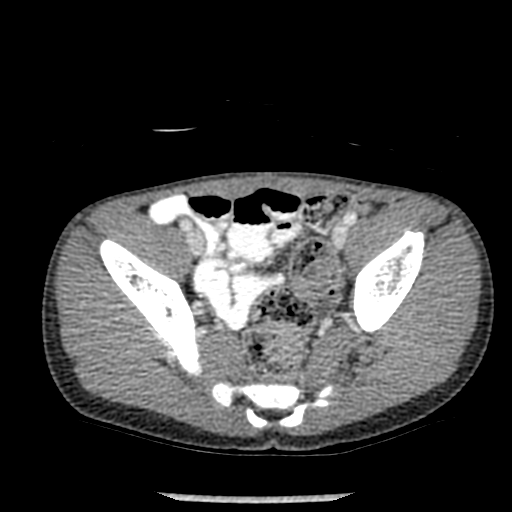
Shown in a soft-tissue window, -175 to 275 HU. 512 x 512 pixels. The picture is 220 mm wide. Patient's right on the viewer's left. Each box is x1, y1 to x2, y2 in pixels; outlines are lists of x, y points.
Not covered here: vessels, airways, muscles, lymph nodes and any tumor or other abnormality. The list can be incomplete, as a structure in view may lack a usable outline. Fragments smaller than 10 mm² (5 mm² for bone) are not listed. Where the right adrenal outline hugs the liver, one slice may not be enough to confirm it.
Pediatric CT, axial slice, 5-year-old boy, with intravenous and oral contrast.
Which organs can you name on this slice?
Small intestine and large intestine.
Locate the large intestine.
Outline [315, 192, 342, 193, 370, 202, 373, 207, 367, 215, 359, 215, 348, 208, 333, 224, 329, 236, 345, 265, 345, 288, 336, 312, 315, 331, 297, 377, 288, 382, 258, 381, 246, 366, 240, 334, 251, 321, 251, 309, 256, 299, 286, 281, 286, 262, 291, 250, 313, 232, 302, 223, 300, 210, 303, 198]; 20.9 cm².
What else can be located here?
Small intestine: outline [257, 185, 300, 193, 297, 218, 305, 231, 259, 270, 261, 273, 281, 272, 284, 279, 255, 297, 246, 324, 233, 331, 222, 323, 194, 289, 194, 272, 206, 248, 198, 226, 185, 215, 167, 225, 158, 224, 149, 217, 148, 209, 154, 202, 177, 194, 223, 192]; 22.1 cm²
Bones: outline [107, 239, 177, 283, 191, 311, 197, 334, 194, 342, 198, 353, 198, 371, 189, 371, 182, 365, 174, 349, 114, 281, 100, 253, 100, 246]; x1=212 y1=383 x2=232 y2=406; x1=242 y1=385 x2=299 y2=408; x1=247 y1=409 x2=266 y2=427; x1=280 y1=404 x2=305 y2=426; outline [407, 229, 411, 232, 421, 232, 423, 235, 419, 270, 396, 310, 378, 329, 367, 331, 362, 328, 354, 313, 356, 277, 368, 263, 393, 245]
Skin surface: outline [233, 172, 308, 172, 344, 176, 430, 192, 460, 208, 483, 242, 494, 290, 489, 341, 467, 383, 439, 409, 410, 425, 370, 439, 308, 451, 195, 447, 110, 425, 77, 411, 64, 398, 50, 373, 41, 332, 44, 279, 61, 232, 80, 210, 107, 196, 167, 182]